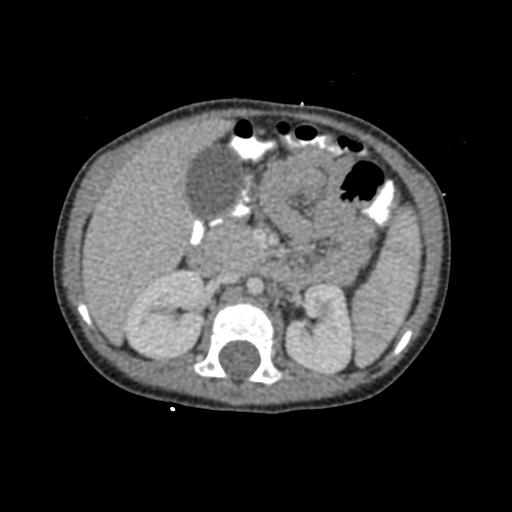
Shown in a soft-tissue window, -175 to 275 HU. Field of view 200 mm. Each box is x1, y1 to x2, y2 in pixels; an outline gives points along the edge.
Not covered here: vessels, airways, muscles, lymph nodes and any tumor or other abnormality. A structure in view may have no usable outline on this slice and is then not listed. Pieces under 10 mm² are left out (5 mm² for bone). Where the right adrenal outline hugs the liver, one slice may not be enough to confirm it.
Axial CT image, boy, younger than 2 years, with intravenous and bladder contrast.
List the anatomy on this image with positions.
Spinal canal at x1=219 y1=340 x2=259 y2=378. Liver: outline [214, 118, 226, 118, 232, 124, 222, 135, 199, 148, 185, 166, 182, 194, 191, 218, 187, 243, 177, 264, 147, 283, 131, 300, 122, 340, 117, 347, 97, 326, 82, 289, 82, 246, 92, 212, 117, 171, 149, 139, 169, 128]. The gallbladder is at outline [217, 143, 228, 146, 238, 155, 243, 166, 243, 181, 234, 203, 222, 215, 206, 219, 195, 215, 188, 206, 184, 194, 184, 176, 192, 157, 206, 146]. Spleen at outline [405, 203, 415, 212, 421, 243, 415, 293, 407, 315, 383, 352, 369, 365, 358, 368, 354, 363, 352, 298, 370, 277, 390, 223]. Pancreas at x1=204 y1=224 x2=264 y2=275. Duodenum at x1=186 y1=244 x2=215 y2=276; x1=257 y1=258 x2=293 y2=283. Small intestine: outline [305, 148, 318, 149, 335, 157, 351, 154, 373, 158, 385, 170, 385, 179, 377, 193, 357, 209, 381, 233, 379, 243, 360, 276, 347, 287, 317, 282, 297, 290, 289, 289, 295, 272, 295, 258, 313, 251, 316, 244, 312, 241, 289, 245, 265, 215, 258, 200, 260, 174, 268, 158, 277, 152, 294, 153]. Large intestine at outline [240, 116, 247, 116, 264, 127, 281, 117, 294, 123, 311, 122, 358, 138, 368, 146, 370, 154, 333, 155, 316, 147, 305, 147, 297, 151, 289, 151, 281, 146, 272, 149, 259, 162, 249, 166, 255, 178, 255, 198, 249, 220, 214, 225, 200, 241, 188, 247, 194, 219, 215, 220, 222, 217, 242, 192, 246, 171, 244, 162, 227, 142, 228, 134]; outline [388, 177, 390, 177, 397, 184, 401, 194, 401, 200, 391, 217, 387, 227, 382, 231, 372, 220, 363, 215, 359, 210, 376, 197]. The right kidney is at outline [181, 269, 195, 272, 204, 283, 203, 321, 197, 341, 186, 353, 173, 359, 159, 360, 141, 355, 126, 339, 126, 320, 130, 308, 136, 297, 154, 280, 165, 273]. The left kidney is at outline [315, 284, 329, 284, 340, 289, 349, 316, 351, 359, 342, 370, 330, 374, 305, 368, 286, 354, 285, 333, 288, 322, 294, 318, 304, 319, 304, 291]. The skeleton is at x1=80 y1=307 x2=89 y2=322; outline [237, 304, 249, 304, 260, 309, 270, 321, 273, 330, 270, 360, 280, 374, 270, 384, 250, 379, 260, 365, 261, 358, 256, 346, 246, 339, 230, 340, 219, 350, 217, 355, 225, 374, 223, 377, 201, 375, 194, 369, 197, 363, 207, 357, 217, 314, 227, 306]; x1=395 y1=331 x2=411 y2=353. Outer skin contour: outline [228, 98, 321, 107, 361, 119, 403, 145, 428, 170, 440, 190, 448, 218, 450, 265, 439, 318, 428, 341, 410, 365, 383, 390, 366, 399, 327, 408, 269, 413, 196, 408, 149, 399, 114, 384, 100, 374, 83, 355, 65, 321, 55, 289, 53, 252, 61, 210, 79, 170, 105, 144, 158, 115, 200, 101].